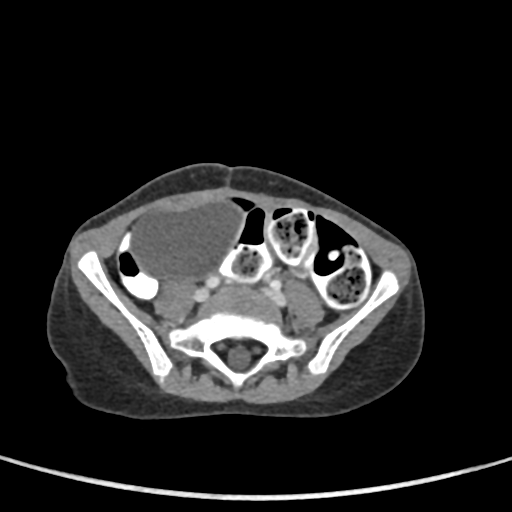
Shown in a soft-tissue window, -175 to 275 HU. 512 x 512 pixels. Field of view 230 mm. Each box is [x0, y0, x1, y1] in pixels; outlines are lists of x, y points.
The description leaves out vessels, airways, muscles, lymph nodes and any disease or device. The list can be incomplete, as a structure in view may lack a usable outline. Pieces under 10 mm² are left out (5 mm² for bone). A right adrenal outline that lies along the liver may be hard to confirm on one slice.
Transverse CT slice, boy aged 2, with contrast.
Structures:
[{"structure": "large bowel", "location": ["outline 128,226 132,227 127,243 131,255 139,269 145,275 158,280 159,283 155,297 149,300 139,299 129,293 123,286 118,275 115,254 118,244", "outline 279,205 304,206 322,212 341,224 359,242 371,271 370,288 362,302 350,309 329,307 302,268 278,258 253,284 239,284 219,273 246,215 258,206 270,209"]},
{"structure": "bladder", "location": ["outline 215,198 230,202 243,213 237,236 216,270 197,278 158,278 145,273 129,247 136,221 152,208 182,210"]},
{"structure": "small bowel", "location": ["[225, 195, 257, 212]"]},
{"structure": "bone", "location": ["outline 89,252 93,252 96,255 107,281 123,306 152,332 169,360 171,366 163,377 160,377 154,372 144,343 130,321 94,285 79,267 80,260", "outline 216,314 230,314 272,324 285,338 302,342 304,345 302,353 297,357 294,354 285,359 270,361 254,370 268,350 262,341 250,336 229,336 214,341 210,349 219,359 231,371 246,375 241,383 236,384 206,359 173,347 170,340 170,334 173,331 185,330", "outline 386,272 391,273 395,277 397,281 396,291 371,310 341,339 323,372 312,372 309,364 316,356 325,337 352,318 366,304 383,274"]},
{"structure": "body surface (skin)", "location": ["outline 200,163 262,168 299,180 380,225 407,248 415,263 423,295 424,334 415,364 395,387 359,408 323,417 210,415 141,420 93,409 74,395 47,333 52,288 72,237 90,218 143,184 177,168"]}]